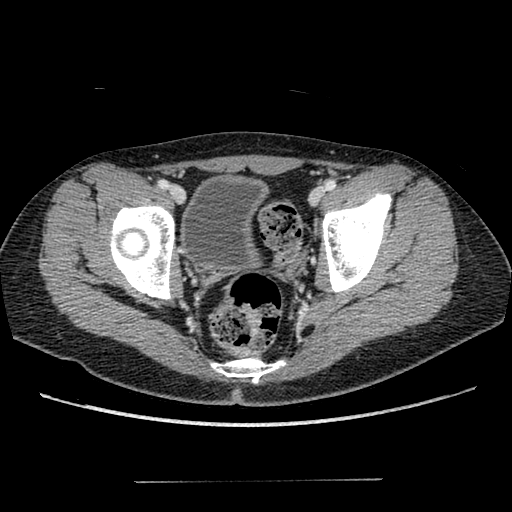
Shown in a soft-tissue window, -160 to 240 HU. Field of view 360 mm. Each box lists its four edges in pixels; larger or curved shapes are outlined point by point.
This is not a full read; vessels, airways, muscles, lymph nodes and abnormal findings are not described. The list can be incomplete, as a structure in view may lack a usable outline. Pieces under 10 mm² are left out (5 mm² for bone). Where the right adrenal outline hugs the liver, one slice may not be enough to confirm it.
Axial CT image, 15 y, boy, with intravenous and oral contrast.
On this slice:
Large intestine: outline (284, 197) (294, 204) (301, 216) (303, 236) (299, 254) (294, 262) (285, 266) (276, 266) (274, 265) (273, 251) (264, 243) (260, 235) (258, 213) (265, 202)
Urinary bladder: outline (219, 174) (257, 178) (269, 188) (249, 225) (251, 241) (261, 264) (257, 267) (234, 271) (210, 270) (192, 262) (183, 250) (181, 222) (184, 211) (199, 183)
Rectum: outline (247, 270) (265, 274) (278, 284) (282, 293) (282, 309) (271, 345) (257, 355) (235, 356) (227, 353) (215, 342) (210, 333) (208, 319) (224, 298) (227, 283) (237, 274)
Right femoral head: outline (129, 234) (136, 234) (143, 240) (143, 248) (140, 251) (130, 252) (126, 250) (124, 247) (124, 238)
Other bones: outline (141, 206) (158, 206) (164, 209) (173, 220) (174, 238) (169, 261) (170, 296) (168, 298) (150, 296) (136, 289) (116, 266) (112, 257) (110, 245) (112, 243) (125, 258) (138, 260) (146, 255) (150, 244) (147, 232) (143, 228) (132, 226) (115, 234) (112, 231) (114, 220) (122, 208); outline (245, 358) (253, 358) (265, 361) (269, 364) (274, 364) (282, 360) (285, 364) (279, 366) (271, 373) (268, 373) (266, 375) (262, 374) (258, 378) (257, 382) (252, 381) (252, 376) (247, 376) (243, 380) (234, 376) (228, 377) (223, 373) (217, 371) (211, 365) (213, 363) (226, 364) (234, 360) (240, 360); outline (376, 194) (387, 194) (390, 204) (384, 220) (382, 241) (374, 262) (367, 274) (356, 284) (345, 290) (334, 291) (329, 280) (323, 220) (327, 213) (360, 206)
Outer skin contour: outline (217, 132) (271, 132) (379, 148) (403, 154) (428, 167) (477, 213) (510, 260) (510, 295) (499, 323) (411, 371) (369, 389) (278, 409) (196, 407) (146, 397) (115, 387) (74, 363) (18, 340) (1, 295) (0, 245) (30, 199) (67, 169) (96, 154)